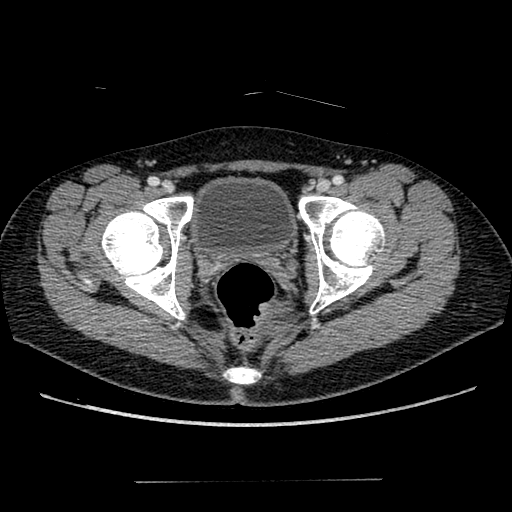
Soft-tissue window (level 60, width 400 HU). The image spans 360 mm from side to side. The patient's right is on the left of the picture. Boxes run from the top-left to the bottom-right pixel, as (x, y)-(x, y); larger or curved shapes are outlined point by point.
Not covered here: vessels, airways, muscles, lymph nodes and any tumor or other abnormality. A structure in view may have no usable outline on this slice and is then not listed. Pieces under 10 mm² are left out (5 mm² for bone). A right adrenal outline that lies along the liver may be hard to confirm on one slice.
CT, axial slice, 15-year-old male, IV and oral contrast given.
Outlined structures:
The urinary bladder is at outline (236, 176) (262, 178) (282, 189) (291, 204) (297, 225) (297, 234) (289, 244) (268, 251) (217, 255) (201, 253) (194, 248) (190, 228) (199, 189) (214, 180). The rectum is at outline (244, 258) (252, 259) (263, 266) (272, 275) (277, 287) (260, 341) (252, 351) (239, 350) (231, 342) (229, 324) (212, 290) (216, 275) (235, 260). The right femoral head is at (84, 280)-(91, 282); outline (125, 212) (143, 214) (150, 218) (157, 228) (157, 242) (161, 247) (161, 254) (156, 263) (142, 273) (130, 275) (120, 273) (106, 255) (102, 246) (102, 238) (108, 223). The left femoral head is at (331, 211)-(384, 265). Other bones: outline (180, 196) (190, 196) (193, 200) (191, 217) (179, 231) (180, 239) (174, 272) (175, 297) (184, 314) (183, 319) (175, 317) (125, 283) (128, 276) (142, 274) (157, 263) (164, 266) (170, 261) (172, 243) (167, 226) (157, 219) (154, 221) (145, 213) (143, 207) (154, 200); (224, 367)-(260, 383); outline (314, 195) (336, 197) (355, 206) (353, 210) (343, 211) (329, 222) (324, 223) (321, 242) (324, 253) (332, 261) (349, 268) (353, 266) (372, 267) (371, 274) (361, 285) (327, 304) (316, 314) (310, 312) (311, 304) (319, 289) (316, 251) (311, 239) (310, 228) (300, 215) (299, 209) (300, 200) (303, 197). Skin surface: outline (226, 126) (280, 128) (334, 142) (385, 150) (423, 166) (452, 184) (484, 214) (510, 249) (510, 295) (501, 321) (489, 331) (390, 381) (337, 399) (281, 409) (249, 409) (237, 405) (233, 406) (234, 409) (216, 409) (215, 406) (193, 407) (143, 397) (81, 373) (20, 342) (12, 331) (1, 295) (0, 239) (1, 230) (28, 193) (51, 176) (88, 160).